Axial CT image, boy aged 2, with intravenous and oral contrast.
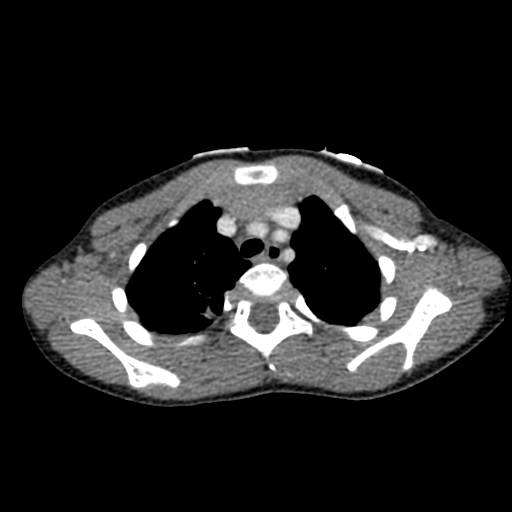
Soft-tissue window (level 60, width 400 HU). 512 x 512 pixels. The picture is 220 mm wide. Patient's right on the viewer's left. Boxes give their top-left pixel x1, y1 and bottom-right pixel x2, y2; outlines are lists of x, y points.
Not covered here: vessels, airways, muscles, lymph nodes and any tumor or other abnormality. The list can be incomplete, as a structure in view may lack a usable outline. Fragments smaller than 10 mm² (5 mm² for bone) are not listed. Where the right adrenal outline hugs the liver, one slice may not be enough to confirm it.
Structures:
Vertebral canal at outline [264, 303, 272, 305, 277, 310, 278, 313, 278, 322, 276, 326, 271, 331, 268, 332, 261, 332, 256, 330, 251, 325, 249, 320, 249, 315, 252, 308]. Right lung: outline [204, 200, 220, 210, 215, 230, 234, 244, 249, 266, 223, 293, 220, 311, 215, 312, 208, 306, 204, 310, 202, 314, 209, 323, 203, 328, 180, 333, 149, 329, 128, 301, 128, 284, 156, 240]. Left lung: outline [312, 196, 328, 208, 377, 265, 377, 303, 351, 325, 319, 317, 290, 279, 288, 268, 296, 258, 292, 236, 302, 223, 300, 205]. The thymus is at outline [281, 183, 291, 184, 297, 188, 298, 192, 294, 200, 289, 204, 277, 204, 263, 207, 258, 214, 250, 218, 240, 216, 231, 211, 224, 200, 226, 191, 234, 187, 246, 185, 274, 185]. Esophagus: x1=252 y1=242 x2=282 y2=264. The bone is at outline [86, 318, 92, 319, 108, 338, 126, 355, 168, 371, 175, 375, 179, 383, 174, 387, 160, 382, 151, 382, 139, 387, 132, 385, 124, 365, 109, 349, 91, 336, 76, 333, 71, 329, 71, 324]; x1=112 y1=288 x2=126 y2=312; x1=123 y1=321 x2=151 y2=345; x1=129 y1=244 x2=145 y2=269; x1=182 y1=336 x2=204 y2=345; x1=224 y1=302 x2=229 y2=309; outline [243, 300, 250, 303, 249, 313, 246, 320, 247, 323, 259, 334, 269, 334, 275, 329, 280, 321, 278, 307, 283, 302, 285, 302, 299, 318, 310, 324, 311, 333, 301, 331, 288, 335, 276, 344, 266, 356, 256, 347, 234, 334, 231, 330, 231, 327, 234, 325, 233, 321, 238, 304]; outline [251, 166, 273, 166, 277, 172, 277, 175, 274, 180, 269, 183, 239, 183, 236, 181, 236, 169]; outline [261, 264, 270, 264, 276, 266, 285, 275, 285, 279, 280, 286, 269, 295, 256, 294, 240, 281, 240, 279, 249, 270, 254, 266, 258, 266]; x1=296 y1=296 x2=318 y2=321; x1=335 y1=205 x2=355 y2=231; x1=344 y1=326 x2=376 y2=341; outline [429, 288, 435, 289, 444, 295, 451, 302, 451, 306, 448, 310, 436, 315, 430, 321, 413, 350, 411, 365, 406, 369, 404, 368, 407, 350, 405, 345, 399, 341, 382, 347, 365, 358, 354, 370, 350, 370, 347, 365, 353, 359, 369, 347, 393, 334, 407, 322, 424, 293]; x1=379 y1=256 x2=394 y2=282; x1=380 y1=297 x2=396 y2=320. Body surface (skin): outline [223, 148, 297, 148, 338, 152, 386, 173, 435, 213, 486, 245, 507, 266, 510, 270, 510, 303, 499, 323, 478, 345, 435, 375, 404, 390, 363, 400, 276, 393, 189, 406, 157, 406, 104, 393, 61, 372, 37, 347, 26, 325, 22, 297, 31, 275, 78, 231, 101, 204, 115, 194, 197, 154].